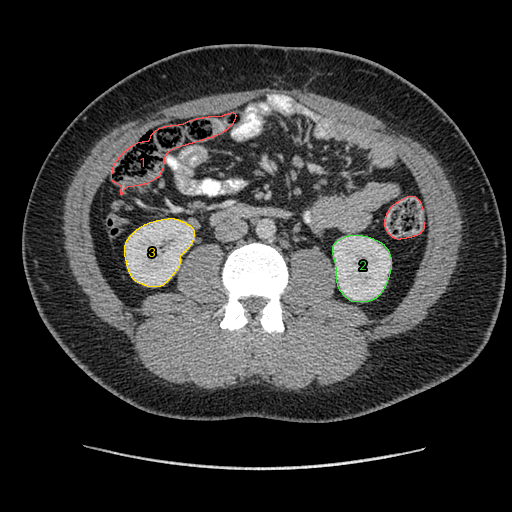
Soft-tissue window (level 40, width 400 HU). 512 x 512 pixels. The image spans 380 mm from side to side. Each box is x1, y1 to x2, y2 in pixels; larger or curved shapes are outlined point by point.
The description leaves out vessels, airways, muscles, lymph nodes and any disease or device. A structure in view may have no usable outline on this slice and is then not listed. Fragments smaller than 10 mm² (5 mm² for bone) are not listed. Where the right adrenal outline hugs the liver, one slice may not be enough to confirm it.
Transverse CT slice, 14 y, female, with intravenous and oral contrast.
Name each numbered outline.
1: large intestine
2: left kidney
3: right kidney
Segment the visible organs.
Duodenum: outline [236, 204, 246, 204, 261, 208, 280, 209, 291, 213, 289, 215, 235, 215, 223, 217, 214, 223, 211, 223, 212, 217, 215, 213]
Small intestine: x1=105 y1=200 x2=128 y2=237; outline [186, 145, 196, 145, 207, 150, 205, 158, 194, 171, 194, 174, 198, 178, 205, 180, 243, 179, 247, 181, 247, 185, 237, 196, 200, 196, 184, 193, 181, 191, 176, 178, 166, 163, 165, 155, 169, 152, 177, 151]; outline [267, 93, 290, 95, 302, 106, 314, 112, 380, 134, 391, 146, 395, 162, 390, 167, 380, 169, 371, 163, 367, 149, 316, 139, 313, 136, 315, 122, 308, 117, 296, 115, 270, 112, 264, 125, 254, 135, 244, 139, 235, 139, 232, 136, 232, 129, 245, 120, 245, 108]; outline [367, 181, 396, 184, 399, 191, 392, 201, 372, 214, 369, 224, 363, 230, 349, 234, 332, 227, 324, 233, 318, 233, 304, 219, 305, 212, 321, 198, 352, 194]
Large intestine: outline [231, 112, 236, 116, 226, 130, 212, 137, 170, 150, 164, 158, 163, 168, 158, 177, 144, 184, 128, 186, 120, 194, 121, 187, 111, 180, 112, 167, 118, 157, 130, 146, 137, 142, 147, 141, 158, 128]; x1=384 y1=196 x2=424 y2=239
Right kidney: outline [168, 218, 178, 219, 190, 225, 194, 230, 193, 240, 180, 256, 177, 269, 163, 285, 147, 286, 139, 283, 131, 277, 128, 271, 124, 256, 125, 242, 136, 229, 144, 224]
Left kidney: outline [348, 235, 373, 238, 384, 244, 389, 251, 391, 257, 389, 277, 381, 293, 372, 300, 351, 301, 342, 294, 337, 286, 332, 246, 337, 240]
Skeleton: outline [252, 243, 273, 248, 281, 256, 287, 269, 287, 283, 278, 298, 283, 324, 281, 332, 264, 330, 260, 321, 262, 310, 271, 299, 254, 294, 240, 296, 237, 299, 244, 309, 247, 320, 243, 326, 233, 330, 220, 326, 224, 318, 225, 306, 230, 298, 230, 293, 223, 282, 226, 261, 233, 251]
Outer skin contour: outline [216, 44, 306, 46, 359, 56, 384, 66, 416, 86, 455, 123, 487, 177, 505, 242, 505, 283, 499, 312, 485, 346, 465, 368, 420, 393, 348, 419, 326, 423, 265, 417, 203, 421, 166, 417, 135, 407, 93, 380, 58, 344, 36, 308, 22, 258, 26, 208, 46, 157, 79, 113, 120, 80, 172, 54]